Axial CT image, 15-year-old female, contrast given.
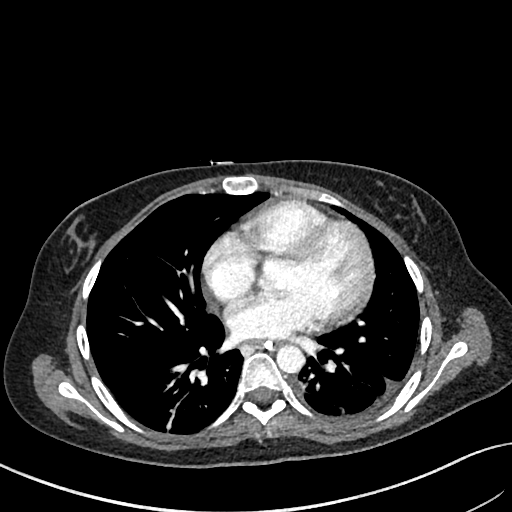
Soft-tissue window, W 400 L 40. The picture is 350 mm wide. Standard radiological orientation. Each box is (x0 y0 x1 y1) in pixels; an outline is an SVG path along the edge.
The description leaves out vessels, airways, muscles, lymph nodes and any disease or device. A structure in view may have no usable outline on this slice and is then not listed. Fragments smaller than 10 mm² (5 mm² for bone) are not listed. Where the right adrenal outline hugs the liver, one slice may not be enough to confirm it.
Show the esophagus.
Outline M264 339H272L277 343L273 355L258 350L259 343Z.
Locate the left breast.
Outline M379 179L386 180L392 184L404 188L415 196L428 222V227L426 229L418 230L387 215L377 206L375 192L376 183Z.
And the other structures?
Spinal canal: outline M260 386H266L276 392L275 398L266 405H258L253 402L250 397V393Z
Right lung: outline M218 192L236 196L263 192L265 195L261 203L214 241L201 265L203 296L208 309L222 323L225 333L220 350L239 351L243 358L240 376L230 403L204 428L190 434L156 431L130 416L102 381L92 358L86 331L88 297L108 253L149 213L185 194Z with a hole M195 369L206 374L204 382L191 376Z
Left lung: outline M340 210L376 228L399 252L417 292L420 323L415 354L404 377L390 383L364 410L334 416L319 413L306 402L298 375L307 359L314 357L319 350L318 337L354 319L372 290L375 273L370 246L363 232Z
Heart: outline M276 197L304 198L335 210L353 223L369 244L374 272L369 296L353 318L334 329L308 337H247L230 328L204 297L201 272L211 245L256 206Z
Right breast: outline M79 210H84L93 221L98 233V242L93 254L83 268L77 273L69 275L64 273L60 264L59 240L67 220Z
Bones: outline M62 382H67L70 384L102 416L115 422L123 430L119 431L106 423L84 402L75 398H70L62 395L58 390V387Z; outline M79 326L83 327L87 337V358L83 356L77 342L76 333Z; outline M98 262L100 264L95 280L87 296L84 297L82 294V290L85 279L91 269Z; outline M93 377L101 382L124 416L140 431L126 425L106 407L92 385Z; outline M258 353L267 355L273 361L281 378L289 387L295 399L310 415L296 409L284 397L285 394L282 389L258 385L243 393L245 401L251 402L262 412L269 410L273 403L279 399L284 402L285 406L263 424L254 415L247 412L242 407L243 403L241 402L226 419L214 425L236 397L239 385L243 379L245 361Z; outline M234 177L253 178L257 186L250 193H229L224 188L223 182L226 178Z; (320 194 339 204); outline M418 371L420 373L419 381L405 403L387 417L383 419H378L392 407L404 386L410 378Z; outline M406 257L409 258L419 270L423 282V287L421 291L418 290L406 266L404 259Z; outline M459 341L463 342L467 346L466 352L463 355L452 358L448 361L426 393L409 410L405 411V408L408 403L433 381L450 350Z; outline M425 318H428L431 324V335L429 343L425 351L422 353L420 336L422 323Z
Skin surface: outline M278 160H324L366 166L399 176L430 194L451 217L473 264L511 302V384L428 427L372 449L336 457L265 465L189 469L126 461L70 445L25 421L15 410L2 384L1 363L26 303L38 254L64 218L100 194L157 172L213 162Z